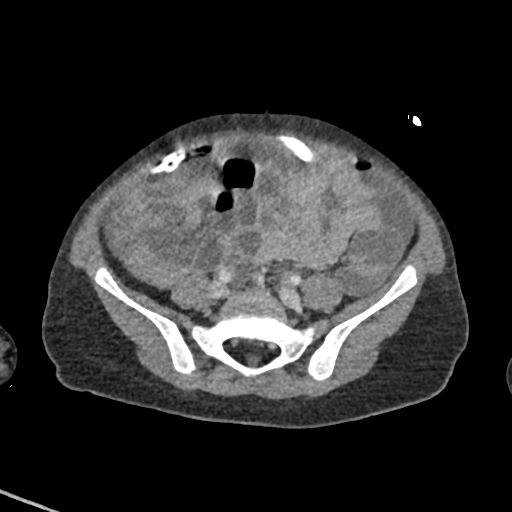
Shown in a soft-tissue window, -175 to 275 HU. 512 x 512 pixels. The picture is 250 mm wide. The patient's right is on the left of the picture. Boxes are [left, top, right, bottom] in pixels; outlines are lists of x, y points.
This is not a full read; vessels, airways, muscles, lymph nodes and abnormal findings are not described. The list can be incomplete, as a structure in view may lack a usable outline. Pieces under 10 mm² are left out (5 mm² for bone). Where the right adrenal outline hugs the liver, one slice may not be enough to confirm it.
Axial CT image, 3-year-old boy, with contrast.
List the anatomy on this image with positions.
Small intestine: outline 240,133 282,135 320,142 375,164 395,179 411,198 415,226 409,241 406,242 404,232 396,225 366,224 358,226 350,234 344,251 324,268 277,258 255,265 243,278 228,268 196,271 168,287 152,285 135,277 121,261 126,236 109,212 115,192 141,168 174,148 206,138
Large intestine: outline 108,216 111,217 117,223 124,237 124,245 118,258 116,258 112,253 106,242 104,235 104,225 106,218; [276, 267, 290, 284]; outline 365,226 397,228 403,235 404,248 397,263 376,288 363,294 351,294 342,288 336,272 346,261 353,235
Bones: outline 102,268 109,273 117,286 127,297 143,308 174,323 191,355 194,366 192,370 187,373 179,371 174,366 168,344 158,327 146,315 117,297 96,281 96,274; outline 238,316 270,317 299,332 308,329 313,332 310,341 295,359 278,367 246,375 204,351 193,335 193,330 196,327 210,329 223,320 with a hole 234,336 255,337 274,342 281,348 281,353 263,368 247,368 236,362 223,350 223,341; outline 409,266 415,271 415,283 356,325 342,342 330,374 323,379 316,379 309,372 308,367 312,356 324,342 327,335 339,324 364,312 378,302 389,291 402,272
Skin surface: outline 1,330 12,340 15,347 15,365 11,374 2,381 1,376 10,368 12,363 12,349 9,342 1,334; outline 226,112 285,112 326,120 378,148 425,191 439,211 451,238 467,310 465,345 449,380 438,393 413,405 354,421 309,429 282,429 173,415 78,391 58,378 42,339 42,319 52,266 78,207 117,166 161,134 191,120